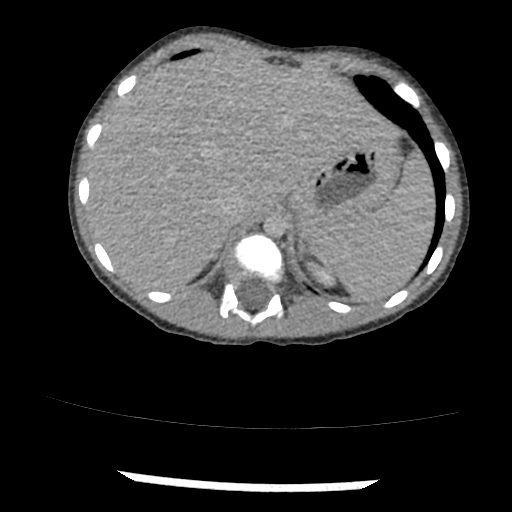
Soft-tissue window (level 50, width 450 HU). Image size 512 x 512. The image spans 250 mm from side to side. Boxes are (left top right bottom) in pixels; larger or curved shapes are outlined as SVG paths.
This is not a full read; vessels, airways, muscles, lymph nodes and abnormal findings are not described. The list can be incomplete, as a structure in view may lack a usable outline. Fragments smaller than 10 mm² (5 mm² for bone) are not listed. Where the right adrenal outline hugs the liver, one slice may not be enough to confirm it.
Pediatric CT, axial slice, boy aged 4, contrast-enhanced.
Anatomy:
- Vertebral canal: (236 279 267 309)
- Left lung: outline M358 76L367 78L374 76L384 81L396 95L416 111L427 129L435 156L443 171L445 186L443 223L436 243L431 250L436 227L437 204L436 188L430 164L409 132L387 117L367 99L355 81Z
- Liver: outline M210 52L243 56L286 69H310L327 74L345 84L401 134L369 137L314 167L284 198L259 207L234 223L223 243L182 285L137 289L116 272L88 220L92 153L111 108L150 72Z
- Spleen: outline M414 151L422 154L433 187L434 217L429 244L416 270L400 287L380 298L362 299L347 289L311 250L308 241L379 211L396 189L406 158Z
- Stomach: outline M376 138L394 140L402 152L399 176L385 202L373 212L337 225L319 236H303L297 228L290 204L296 189L321 165Z
- Right adrenal: (212 248 222 260)
- Left adrenal: (298 239 310 261)
- Left kidney: outline M305 260H312L327 269L334 275L335 284L332 286H327L316 281L309 274L304 263Z
- Bone: (78 178 88 203); (87 124 101 146); (95 243 113 271); (118 76 135 96); (148 291 170 302); outline M228 284H231L233 286V292L238 302L236 306L237 309L246 313L251 319L257 314L265 311L270 300L276 294L279 296V302L281 305V315L278 316L276 313L264 318L261 321L252 323L242 318L231 309H229L227 312V316L223 317L220 313V308L222 305L225 289Z; (236 235 281 279); (328 302 350 312); (385 290 407 307); (395 83 419 106); (427 247 442 273); (435 142 449 169); (445 195 455 220)
- Body surface (skin): outline M196 26L226 28L284 46L363 48L396 62L420 84L456 142L463 163L469 204L467 229L457 257L445 281L429 299L391 323L353 337L304 345H229L166 331L125 305L99 281L78 248L70 221L68 181L76 138L98 97L127 64L163 37Z